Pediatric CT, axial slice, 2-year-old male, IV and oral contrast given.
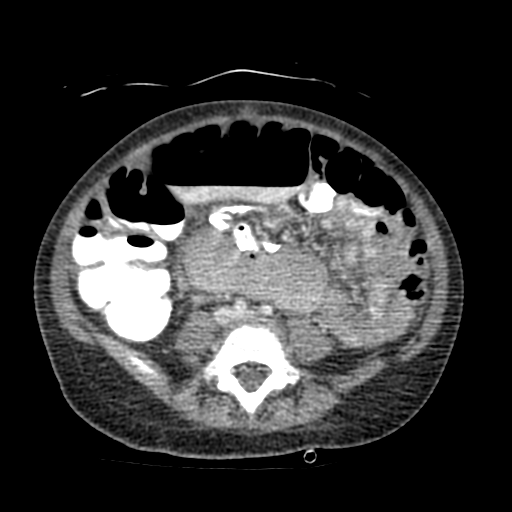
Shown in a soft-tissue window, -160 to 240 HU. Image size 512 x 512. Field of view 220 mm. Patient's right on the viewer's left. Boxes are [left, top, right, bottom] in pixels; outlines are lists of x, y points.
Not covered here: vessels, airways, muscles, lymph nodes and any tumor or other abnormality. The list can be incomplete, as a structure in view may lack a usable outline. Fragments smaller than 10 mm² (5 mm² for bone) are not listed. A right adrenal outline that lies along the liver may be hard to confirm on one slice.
On this slice:
| Structure | Location |
|---|---|
| Small intestine | outline 316,132 323,132 355,148 390,173 405,190 427,242 426,304 401,336 382,346 365,349 346,347 312,319 312,311 323,300 332,283 330,269 318,254 297,250 243,251 221,228 211,225 207,219 208,207 221,201 274,207 289,204 310,176 310,148 |
| Large intestine | outline 242,119 269,119 309,128 309,174 296,194 285,203 263,204 236,199 213,201 204,211 206,223 223,233 243,253 303,253 319,258 329,275 325,292 310,310 300,313 251,295 192,289 174,305 166,325 153,339 135,342 116,335 107,324 104,312 86,306 77,291 72,241 86,200 111,171 166,138 195,126 |
| Bones | [130, 356, 153, 373]; outline 244,325 266,328 272,333 281,346 284,358 297,371 298,376 293,383 288,382 282,388 272,389 253,412 247,411 232,392 219,389 218,376 212,374 207,377 206,371 228,336 with a hole 247,360 265,363 272,370 263,383 250,393 245,391 230,373 235,364 |
| Skin surface | outline 221,100 292,104 321,112 357,128 403,163 433,197 449,225 463,276 463,305 457,335 443,372 425,403 406,423 385,437 356,447 262,459 178,458 139,451 108,437 81,418 60,389 42,340 33,295 36,258 50,220 80,177 127,134 171,110 |